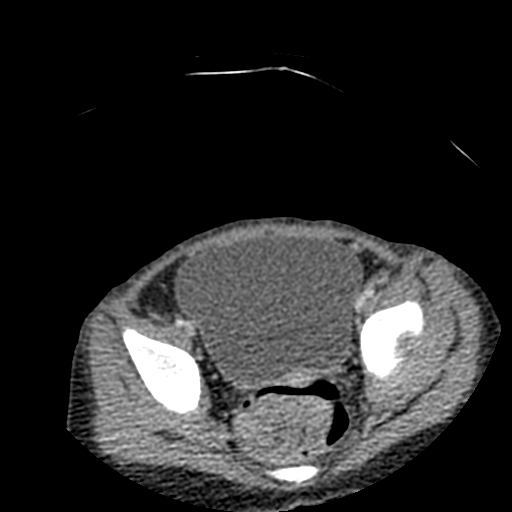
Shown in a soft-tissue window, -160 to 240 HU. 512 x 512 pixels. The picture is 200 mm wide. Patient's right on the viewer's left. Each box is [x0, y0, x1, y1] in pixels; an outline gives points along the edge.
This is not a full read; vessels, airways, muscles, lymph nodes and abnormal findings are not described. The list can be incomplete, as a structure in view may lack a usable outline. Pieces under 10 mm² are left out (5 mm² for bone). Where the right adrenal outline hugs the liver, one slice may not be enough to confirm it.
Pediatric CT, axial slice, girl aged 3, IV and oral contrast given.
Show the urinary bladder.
Outline 262,232 327,236 341,242 357,256 361,282 355,301 351,346 345,360 325,374 254,387 236,387 222,377 200,333 185,315 176,294 176,277 183,262 196,251 222,240; 35.1 cm².
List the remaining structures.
Rectum: outline 318,378 336,382 347,399 351,421 343,441 325,455 305,462 269,464 247,458 234,442 231,431 239,396 261,386; 13.0 cm²
Bones: outline 127,329 176,347 193,359 198,369 200,388 197,406 194,409 181,413 166,408 154,397 146,386 124,341 123,335; [270, 466, 316, 481]; outline 406,302 414,302 418,305 422,315 421,328 417,334 413,334 412,330 406,329 395,338 396,344 393,347 393,353 395,358 400,359 386,375 380,377 368,371 363,360 361,350 363,326 375,313
Skin surface: outline 268,216 333,220 440,254 464,270 481,287 495,312 497,335 481,376 459,410 418,453 390,473 313,508 302,505 279,511 232,511 215,507 211,510 135,481 103,461 74,434 68,421 70,368 86,317 115,286 195,234 236,220